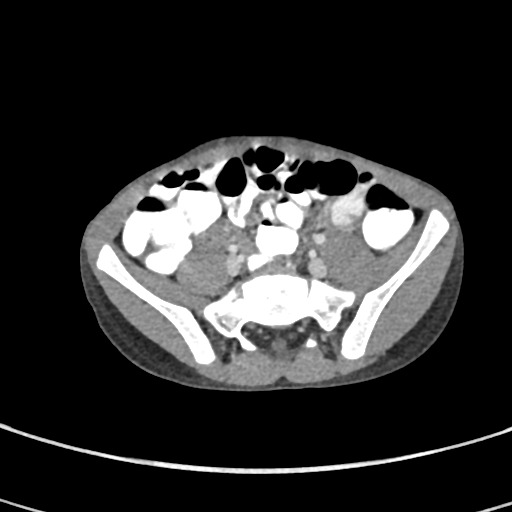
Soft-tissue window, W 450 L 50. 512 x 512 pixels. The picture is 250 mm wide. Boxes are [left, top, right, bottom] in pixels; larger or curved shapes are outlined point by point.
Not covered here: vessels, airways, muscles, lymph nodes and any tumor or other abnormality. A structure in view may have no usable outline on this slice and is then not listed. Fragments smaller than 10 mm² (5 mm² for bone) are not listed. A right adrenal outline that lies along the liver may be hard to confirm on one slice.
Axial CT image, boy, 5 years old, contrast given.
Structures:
Large intestine: outline 188,165 201,169 219,198 221,213 193,238 190,251 177,269 171,275 164,275 152,271 126,252 122,231 128,214 146,188 164,172; outline 307,157 344,158 359,170 373,172 374,178 356,184 346,195 325,198 302,224 299,243 292,253 279,254 269,263 249,271 246,261 254,246 260,219 266,217 275,222 277,220 274,204 283,190 282,182; outline 377,182 386,184 397,192 409,203 413,213 411,229 401,240 385,251 370,247 366,243 361,229 365,212 364,196 367,190. Small intestine at outline 255,143 270,143 300,157 297,168 281,180 281,192 272,204 275,219 262,215 257,220 253,244 248,251 234,243 225,247 197,247 194,239 213,225 223,212 222,200 200,164 218,156 236,154; outline 376,178 377,179 365,190 363,194 363,213 355,223 331,232 321,233 316,230 315,220 322,205 328,199 332,197 347,196 356,186 368,184. Skeleton at outline 105,244 112,249 127,272 140,285 160,299 184,307 190,312 213,351 215,357 211,362 208,364 198,363 183,336 161,312 98,268 96,262; outline 266,274 288,274 303,278 309,289 311,281 316,279 337,290 352,292 354,299 340,311 339,320 329,331 312,316 281,325 247,321 241,326 240,333 255,347 247,350 237,337 221,333 203,311 232,289 238,298 242,297 243,283; [306, 340, 313, 347]; outline 435,209 448,223 446,232 387,301 369,335 363,354 355,359 345,357 341,352 342,339 364,296 384,284 407,261 421,237 430,213. Outer skin contour: outline 224,136 301,136 318,140 414,176 436,188 450,202 463,236 461,287 445,328 422,355 396,371 349,385 275,391 216,391 189,387 153,375 127,359 112,344 90,306 82,283 80,246 87,226 127,184 139,176 199,144.